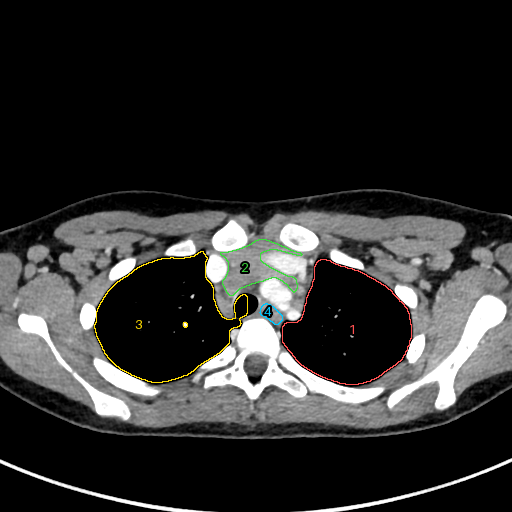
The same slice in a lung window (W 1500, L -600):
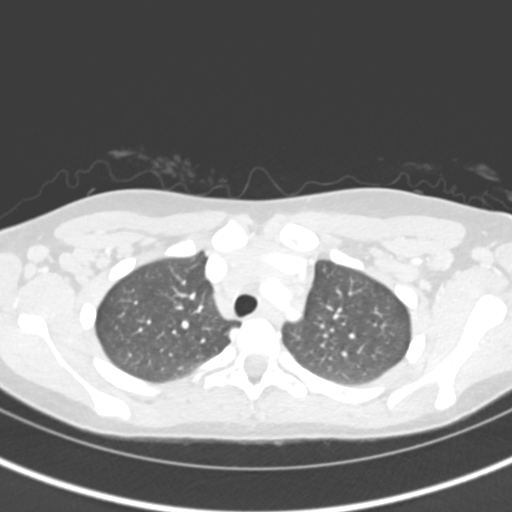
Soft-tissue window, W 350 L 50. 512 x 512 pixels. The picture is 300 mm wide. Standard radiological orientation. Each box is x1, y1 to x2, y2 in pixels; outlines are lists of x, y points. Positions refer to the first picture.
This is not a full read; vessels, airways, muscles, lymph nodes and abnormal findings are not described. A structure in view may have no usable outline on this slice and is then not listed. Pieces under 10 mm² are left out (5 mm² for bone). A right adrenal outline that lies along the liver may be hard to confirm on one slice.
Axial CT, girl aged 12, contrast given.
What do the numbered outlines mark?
1: left lung
2: thymus
3: right lung
4: esophagus
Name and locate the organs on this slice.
| Organ or tissue | Where |
|---|---|
| Right lung | outline [200, 251, 207, 257, 205, 276, 213, 287, 215, 304, 223, 317, 234, 318, 236, 299, 242, 294, 247, 296, 247, 313, 239, 319, 240, 325, 229, 331, 229, 343, 187, 375, 168, 381, 151, 382, 120, 369, 104, 353, 94, 328, 97, 308, 107, 291, 143, 264, 161, 258, 189, 257] |
| Thymus | outline [258, 239, 269, 240, 302, 254, 296, 255, 276, 249, 270, 249, 260, 254, 260, 259, 264, 263, 296, 279, 297, 288, 294, 292, 285, 283, 275, 277, 242, 287, 233, 295, 229, 295, 226, 292, 222, 280, 227, 273, 228, 262, 220, 252, 241, 248] |
| Spinal canal | x1=245 y1=356 x2=266 y2=375 |
| Esophagus | x1=259 y1=303 x2=282 y2=324 |
| Left lung | outline [320, 259, 358, 270, 375, 279, 390, 289, 407, 308, 411, 338, 405, 354, 395, 365, 370, 381, 345, 384, 322, 377, 301, 365, 282, 342, 284, 323, 296, 322, 302, 316, 314, 278, 314, 266] |
| Bones | outline [21, 314, 39, 316, 43, 319, 46, 324, 47, 332, 53, 346, 61, 358, 71, 369, 71, 371, 64, 367, 57, 360, 48, 343, 40, 335, 32, 332, 25, 332, 21, 329, 18, 323, 18, 318]; outline [74, 373, 98, 391, 121, 400, 127, 407, 129, 416, 125, 419, 120, 415, 98, 413, 95, 409, 94, 402, 89, 392, 74, 376]; x1=79 y1=303 x2=95 y2=329; outline [95, 358, 103, 360, 118, 370, 141, 381, 146, 387, 157, 390, 157, 392, 153, 395, 147, 395, 129, 391, 114, 385, 97, 370, 94, 365]; outline [129, 258, 135, 261, 134, 266, 124, 275, 115, 279, 110, 279, 109, 275, 111, 270, 121, 261]; x1=166 y1=240 x2=195 y2=255; outline [253, 319, 263, 319, 271, 326, 277, 336, 279, 346, 275, 358, 277, 366, 305, 387, 305, 395, 294, 396, 273, 383, 266, 385, 255, 398, 250, 398, 242, 388, 230, 383, 204, 386, 207, 377, 230, 368, 234, 364, 235, 358, 217, 367, 204, 368, 202, 366, 229, 346, 234, 349, 234, 356, 237, 357, 243, 350, 238, 344, 238, 332, 244, 322] with a hole [251, 351, 260, 351, 270, 356, 268, 367, 260, 383, 255, 386, 252, 386, 247, 380, 243, 370, 244, 358]; x1=212 y1=220 x2=247 y2=251; outline [282, 353, 287, 353, 299, 366, 308, 372, 339, 386, 355, 389, 379, 387, 382, 388, 382, 390, 377, 395, 360, 402, 355, 403, 337, 400, 324, 393, 311, 390, 302, 379, 281, 363, 279, 356]; x1=280 y1=224 x2=318 y2=251; outline [333, 250, 359, 261, 363, 267, 353, 267, 334, 261, 331, 258, 331, 252]; outline [485, 295, 500, 300, 505, 306, 505, 314, 499, 323, 485, 331, 475, 349, 458, 368, 453, 380, 454, 401, 445, 407, 436, 406, 435, 402, 440, 385, 435, 380, 418, 386, 390, 407, 388, 400, 394, 392, 422, 379, 456, 348, 472, 310, 478, 300]; x1=395 y1=285 x2=416 y2=307; x1=407 y1=334 x2=424 y2=362 |
| Skin surface | outline [364, 188, 408, 192, 510, 214, 510, 391, 449, 423, 410, 433, 379, 437, 221, 439, 124, 436, 92, 431, 50, 415, 1, 389, 1, 229, 33, 220, 85, 198, 123, 190, 154, 190, 221, 200, 268, 201] |